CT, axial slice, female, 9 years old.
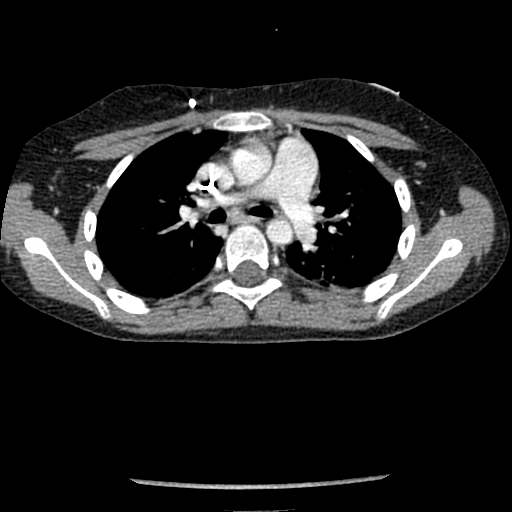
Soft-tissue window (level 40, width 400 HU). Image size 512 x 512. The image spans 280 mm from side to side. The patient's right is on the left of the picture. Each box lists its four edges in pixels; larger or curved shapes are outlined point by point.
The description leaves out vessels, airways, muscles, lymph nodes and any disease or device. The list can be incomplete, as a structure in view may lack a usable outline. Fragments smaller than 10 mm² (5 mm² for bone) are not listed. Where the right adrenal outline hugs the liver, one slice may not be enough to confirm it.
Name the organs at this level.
Vertebral canal, right lung, left lung, thymus and esophagus.
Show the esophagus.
At left=230, top=216, right=259, bottom=224.
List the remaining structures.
- Vertebral canal: left=235, top=261, right=260, bottom=285
- Right lung: outline (212, 131) (225, 133) (225, 138) (181, 186) (185, 192) (183, 196) (174, 198) (179, 201) (178, 219) (151, 231) (154, 236) (162, 236) (184, 226) (192, 232) (198, 225) (204, 226) (213, 237) (221, 240) (211, 266) (198, 279) (188, 281) (178, 291) (143, 293) (127, 287) (104, 261) (96, 237) (98, 216) (110, 192) (128, 167) (153, 146) (177, 134) (197, 136) with a hole (157, 192) (170, 202) (160, 204) (156, 200)
- Left lung: outline (309, 130) (344, 140) (395, 195) (399, 208) (399, 233) (395, 247) (384, 267) (366, 279) (352, 281) (343, 273) (329, 274) (325, 262) (300, 271) (288, 260) (287, 252) (293, 244) (298, 244) (297, 253) (308, 259) (318, 254) (322, 232) (345, 236) (340, 224) (344, 224) (363, 243) (366, 242) (354, 230) (350, 220) (350, 212) (355, 207) (352, 201) (341, 210) (337, 207) (327, 209) (323, 197) (320, 201) (322, 166) (316, 148) (305, 135)
- Thymus: left=263, top=130, right=282, bottom=138
- Bone: outline (29, 237) (40, 238) (45, 243) (50, 253) (62, 270) (79, 286) (99, 298) (109, 310) (110, 316) (105, 318) (103, 317) (94, 301) (77, 290) (61, 274) (50, 259) (41, 254) (33, 254) (28, 251) (24, 244) (24, 241); left=84, top=211, right=95, bottom=241; left=84, top=250, right=102, bottom=279; left=107, top=156, right=131, bottom=186; outline (110, 288) (122, 291) (138, 298) (141, 300) (148, 310) (145, 313) (130, 313) (122, 309) (116, 305) (107, 294) (107, 291); left=214, top=112, right=269, bottom=130; outline (271, 278) (278, 280) (281, 284) (269, 293) (259, 298) (252, 308) (250, 308) (244, 302) (240, 301) (236, 297) (227, 292) (214, 290) (214, 288) (218, 284) (226, 280) (229, 280) (237, 287) (254, 288) (264, 284); left=226, top=226, right=268, bottom=271; left=348, top=136, right=373, bottom=160; outline (390, 274) (396, 274) (396, 278) (393, 285) (382, 296) (372, 301) (366, 301) (365, 291) (367, 287) (375, 281); outline (448, 239) (459, 240) (462, 244) (461, 249) (454, 256) (444, 258) (436, 263) (415, 286) (402, 296) (400, 296) (391, 305) (384, 317) (380, 317) (378, 315) (378, 311) (382, 304) (389, 297) (401, 291) (412, 283) (431, 263) (438, 254) (444, 242); left=394, top=179, right=410, bottom=211; left=398, top=225, right=415, bottom=258
- Body surface (skin): outline (328, 77) (370, 82) (393, 90) (455, 133) (487, 169) (510, 217) (510, 253) (493, 278) (468, 300) (412, 329) (380, 339) (281, 343) (144, 342) (111, 339) (65, 323) (28, 305) (1, 283) (1, 210) (25, 147) (43, 129) (127, 86) (174, 84) (232, 88)